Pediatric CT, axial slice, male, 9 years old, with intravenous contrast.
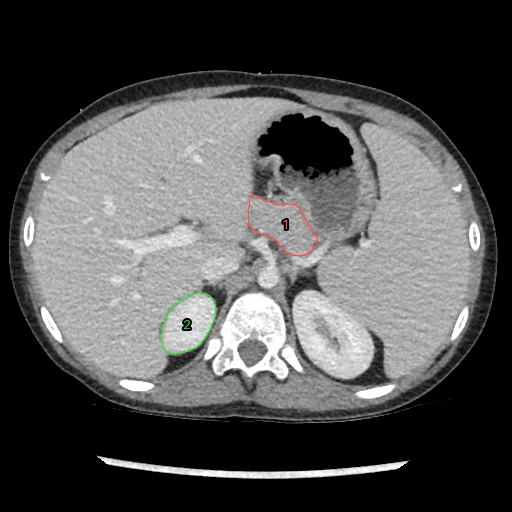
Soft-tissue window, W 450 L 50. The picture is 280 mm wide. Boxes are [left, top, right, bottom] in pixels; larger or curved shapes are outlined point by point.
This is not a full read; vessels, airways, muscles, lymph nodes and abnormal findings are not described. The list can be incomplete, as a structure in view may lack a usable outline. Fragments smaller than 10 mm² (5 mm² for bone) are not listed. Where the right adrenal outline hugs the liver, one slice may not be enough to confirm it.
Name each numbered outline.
1: pancreas
2: right kidney
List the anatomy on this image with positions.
Spinal canal at [237, 339, 267, 366]. Liver: outline 244,97 277,98 297,104 271,115 252,140 244,258 237,260 217,253 202,262 201,286 173,303 161,321 158,335 166,363 159,372 134,378 102,369 71,345 56,323 38,285 32,250 38,206 47,184 62,158 73,147 146,108 184,99; about 131.3 cm² on this slice. The spleen is at outline 366,122 396,133 435,165 457,201 468,242 467,282 453,325 428,357 406,375 394,379 384,371 381,338 322,291 316,271 320,258 334,247 360,247 369,240 370,219 380,199 381,188 376,163 361,132 361,126; about 65.5 cm² on this slice. Stomach at outline 294,107 323,110 346,122 355,133 373,174 376,198 371,212 363,227 346,239 333,241 318,235 299,203 278,185 273,164 252,161 252,144 260,128 275,114; about 32.7 cm² on this slice. Pancreas at outline 251,195 276,204 294,204 298,206 316,235 317,242 314,248 305,255 292,255 286,252 271,237 253,230 248,224 248,206; about 7.9 cm² on this slice. The right kidney is at [161, 292, 215, 354]; about 7.4 cm² on this slice. The left kidney is at outline 305,289 319,292 368,331 375,352 364,372 351,379 334,377 316,366 304,352 293,322 292,303 296,294; about 14.9 cm² on this slice. The skeleton is at [23, 217, 34, 245]; [41, 174, 49, 180]; [41, 307, 61, 341]; [120, 380, 153, 391]; outline 259,293 271,299 282,314 285,340 278,349 277,356 285,364 287,374 281,378 273,371 265,369 249,376 238,367 230,367 219,374 216,373 213,362 221,349 206,359 204,356 210,340 217,338 223,345 220,332 231,307 242,296 with a hole 250,336 256,336 261,340 268,351 259,362 248,368 238,355 237,345; [282, 346, 301, 371]; [356, 384, 393, 398]; [451, 307, 467, 339]; [453, 185, 461, 191]; [469, 223, 479, 250]. Outer skin contour: outline 206,70 302,74 377,88 406,100 424,112 462,154 491,211 497,246 495,286 487,319 475,343 458,365 429,392 390,413 348,421 286,423 239,417 167,417 133,411 101,398 61,369 41,347 18,304 8,253 14,197 30,160 55,130 98,98 144,80.